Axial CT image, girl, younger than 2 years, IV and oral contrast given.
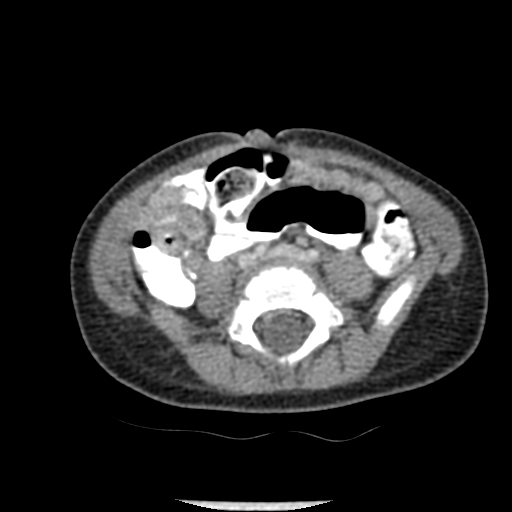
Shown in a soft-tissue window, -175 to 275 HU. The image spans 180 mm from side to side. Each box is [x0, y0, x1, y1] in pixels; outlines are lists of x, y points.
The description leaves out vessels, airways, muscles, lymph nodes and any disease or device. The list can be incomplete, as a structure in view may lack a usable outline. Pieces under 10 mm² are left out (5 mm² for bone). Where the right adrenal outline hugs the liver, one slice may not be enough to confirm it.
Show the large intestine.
Outline 251,144 289,150 294,159 321,182 334,184 360,197 367,206 367,224 362,238 352,247 338,248 306,234 298,224 290,225 262,245 223,257 193,287 195,297 188,306 172,307 164,303 144,285 136,270 128,240 134,220 166,180; outline 388,201 397,202 409,218 416,247 404,270 399,275 391,278 378,275 361,255 362,250 373,237 380,208.
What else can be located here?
- Bones: outline 275,267 291,268 307,275 315,285 313,293 321,292 340,312 343,319 341,323 327,328 329,334 324,341 292,362 287,358 298,350 316,326 316,321 301,309 281,307 258,315 251,328 259,342 259,349 233,339 229,332 240,301 249,298 246,295 249,282 264,270; [378, 281, 411, 324]
- Skin surface: outline 298,128 331,131 369,144 441,185 466,209 479,235 487,277 486,317 473,351 454,370 421,387 302,413 253,414 184,408 152,399 118,381 98,363 87,347 72,302 72,250 92,208 132,168 181,140 209,133 270,133